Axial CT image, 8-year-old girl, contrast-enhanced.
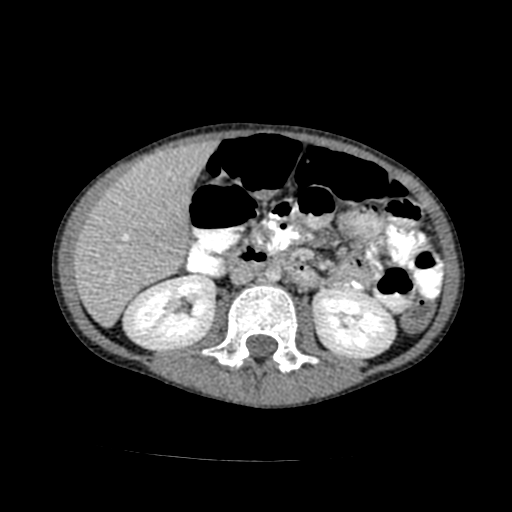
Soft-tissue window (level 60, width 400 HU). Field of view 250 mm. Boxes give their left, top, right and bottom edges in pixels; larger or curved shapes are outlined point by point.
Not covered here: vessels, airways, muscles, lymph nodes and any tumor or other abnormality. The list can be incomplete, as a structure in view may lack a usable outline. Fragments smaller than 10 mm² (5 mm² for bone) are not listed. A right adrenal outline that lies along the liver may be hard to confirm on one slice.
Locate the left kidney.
Outline (328, 287) (359, 290) (373, 298) (392, 316) (396, 333) (386, 349) (372, 357) (352, 358) (332, 352) (320, 341) (313, 316) (313, 298) (317, 292).
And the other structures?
Liver: outline (211, 140) (214, 143) (189, 190) (186, 247) (179, 267) (139, 288) (124, 303) (113, 323) (103, 326) (85, 307) (75, 278) (75, 250) (86, 216) (106, 188) (135, 162) (161, 150)
Right kidney: outline (191, 274) (209, 278) (216, 286) (215, 311) (209, 331) (191, 345) (170, 350) (153, 350) (133, 341) (122, 326) (122, 316) (128, 304) (155, 284)
Large bowel: outline (258, 131) (296, 136) (378, 162) (395, 174) (411, 195) (344, 204) (333, 192) (320, 185) (278, 194) (262, 208) (227, 251) (224, 277) (187, 271) (184, 263) (191, 239) (189, 202) (208, 158) (222, 138); left=399, top=298, right=438, bottom=336
Duodenum: outline (246, 242) (262, 248) (275, 258) (293, 258) (303, 262) (315, 272) (320, 278) (321, 283) (317, 287) (304, 286) (296, 283) (288, 277) (281, 266) (276, 264) (269, 265) (261, 272) (256, 272) (241, 263) (229, 265) (227, 257) (230, 250)
Small bowel: outline (310, 188) (325, 189) (342, 206) (401, 199) (418, 202) (423, 208) (423, 227) (444, 265) (440, 294) (421, 297) (395, 314) (374, 295) (356, 285) (325, 285) (324, 276) (335, 259) (332, 251) (306, 245) (284, 254) (275, 254) (248, 239) (248, 233) (272, 205)
Bone: outline (256, 286) (278, 288) (289, 297) (297, 325) (295, 348) (301, 354) (315, 358) (315, 363) (304, 361) (296, 369) (282, 371) (279, 368) (280, 364) (273, 358) (278, 342) (264, 333) (252, 334) (246, 338) (248, 355) (241, 360) (240, 365) (222, 364) (213, 355) (202, 352) (220, 344) (226, 338) (228, 315) (234, 301) (245, 290)
Body surface (skin): outline (214, 124) (243, 124) (266, 129) (305, 128) (339, 136) (399, 164) (433, 192) (457, 234) (464, 277) (455, 317) (429, 354) (411, 367) (351, 393) (310, 405) (267, 409) (219, 401) (178, 389) (114, 365) (80, 341) (60, 309) (52, 281) (53, 245) (66, 210) (94, 177) (122, 157) (170, 134)